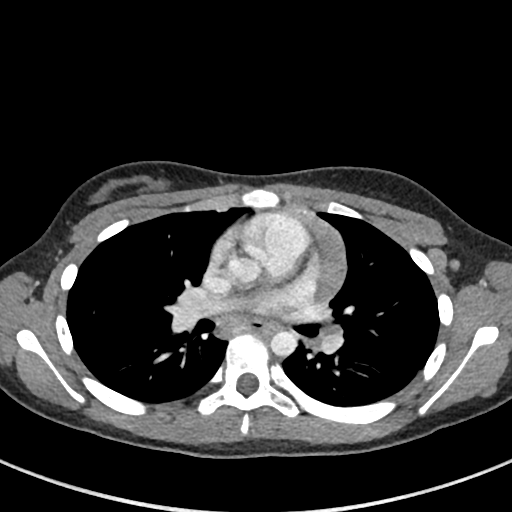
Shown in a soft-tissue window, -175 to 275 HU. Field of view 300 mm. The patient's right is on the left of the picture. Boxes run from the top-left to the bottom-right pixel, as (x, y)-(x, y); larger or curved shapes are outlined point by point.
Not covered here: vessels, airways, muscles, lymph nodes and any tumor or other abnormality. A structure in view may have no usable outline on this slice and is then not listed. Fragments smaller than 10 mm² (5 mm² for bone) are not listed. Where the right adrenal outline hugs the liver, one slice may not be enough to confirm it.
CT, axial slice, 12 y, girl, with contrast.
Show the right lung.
Outline (232, 208) (244, 211) (212, 243) (199, 283) (194, 285) (185, 279) (183, 289) (174, 301) (163, 307) (171, 316) (170, 330) (174, 335) (189, 335) (203, 319) (213, 323) (211, 331) (201, 333) (200, 337) (205, 340) (211, 334) (226, 342) (223, 358) (215, 372) (192, 393) (159, 402) (136, 399) (104, 384) (81, 359) (68, 325) (68, 295) (80, 266) (101, 243) (135, 224) (173, 213) (219, 213).
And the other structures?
- Right breast: outline (134, 173) (151, 173) (165, 176) (172, 182) (173, 186) (170, 190) (142, 193) (108, 203) (90, 206) (86, 204) (90, 194) (109, 178) (117, 175)
- Heart: outline (265, 210) (280, 210) (291, 215) (309, 231) (316, 243) (319, 266) (314, 293) (316, 317) (312, 322) (284, 323) (256, 312) (227, 310) (216, 306) (202, 286) (215, 242) (242, 218)
- Vertebral canal: (237, 374)-(257, 394)
- Esophagus: (239, 316)-(280, 339)
- Left lung: outline (323, 213) (362, 220) (399, 245) (425, 274) (437, 302) (437, 335) (425, 363) (400, 389) (368, 403) (336, 405) (317, 399) (302, 390) (286, 374) (283, 366) (299, 346) (306, 350) (308, 360) (320, 354) (333, 356) (337, 366) (338, 351) (345, 341) (344, 330) (336, 320) (331, 303) (348, 273) (346, 244) (342, 234) (321, 217) with a hole (348, 305) (355, 307) (351, 315) (342, 313); (297, 324)-(317, 336)
- Thymus: outline (297, 210) (310, 212) (330, 224) (336, 229) (343, 241) (346, 261) (345, 276) (337, 292) (330, 299) (322, 303) (317, 299) (321, 270) (319, 247) (310, 230) (293, 213)
- Bone: outline (24, 329) (29, 330) (35, 336) (57, 372) (64, 381) (83, 398) (82, 402) (75, 399) (69, 393) (58, 379) (54, 371) (41, 356) (35, 352) (24, 349) (18, 343) (16, 336) (20, 331); (55, 316)-(72, 353); (61, 264)-(77, 289); outline (84, 378) (94, 380) (107, 388) (139, 403) (143, 406) (144, 412) (136, 415) (126, 414) (111, 408) (99, 400) (86, 387) (83, 382); outline (122, 220) (126, 220) (128, 222) (124, 228) (103, 240) (98, 240) (97, 237) (104, 229); outline (245, 334) (251, 335) (265, 347) (268, 356) (266, 365) (270, 374) (271, 367) (278, 365) (297, 388) (314, 400) (342, 408) (382, 402) (392, 403) (394, 406) (385, 415) (365, 424) (329, 420) (303, 408) (271, 376) (269, 384) (297, 408) (298, 412) (293, 417) (270, 405) (240, 409) (222, 404) (211, 413) (203, 414) (198, 409) (201, 401) (220, 390) (225, 383) (230, 341) with a hole (244, 372) (255, 374) (259, 380) (258, 389) (248, 398) (244, 398) (235, 388) (237, 378); (212, 368)-(222, 381); (241, 415)-(248, 433); (242, 190)-(277, 207); (328, 202)-(360, 217); outline (412, 249) (421, 252) (429, 260) (433, 268) (432, 273) (426, 272) (414, 261) (410, 254) (410, 250); outline (486, 326) (493, 326) (497, 328) (498, 335) (495, 340) (490, 344) (483, 344) (478, 346) (467, 359) (459, 373) (446, 389) (431, 403) (423, 413) (420, 413) (420, 408) (450, 378) (459, 367) (467, 355) (471, 347) (475, 333) (478, 329); outline (440, 344) (445, 345) (445, 353) (442, 362) (437, 371) (429, 379) (426, 379) (424, 376) (424, 368) (429, 357); (438, 294)-(453, 325)
- Body surface (skin): outline (144, 160) (180, 162) (236, 174) (275, 174) (324, 166) (388, 170) (418, 183) (479, 230) (510, 243) (510, 401) (418, 439) (364, 453) (215, 459) (145, 449) (78, 431) (47, 419) (2, 393) (1, 263) (36, 241) (66, 199) (85, 181) (114, 166)